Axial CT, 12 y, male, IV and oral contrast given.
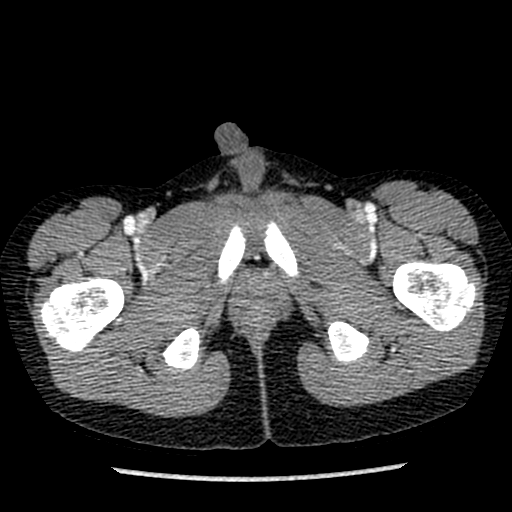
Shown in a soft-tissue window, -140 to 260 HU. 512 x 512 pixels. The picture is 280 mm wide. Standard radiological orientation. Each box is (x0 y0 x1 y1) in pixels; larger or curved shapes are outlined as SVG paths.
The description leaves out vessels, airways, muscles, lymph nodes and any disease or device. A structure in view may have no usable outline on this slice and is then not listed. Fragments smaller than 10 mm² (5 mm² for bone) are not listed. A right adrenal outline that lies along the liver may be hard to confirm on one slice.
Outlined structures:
Right proximal femur: outline M95 279L111 280L119 286L123 295L121 308L81 348L68 349L62 346L47 329L43 316L44 306L57 288Z. Rectum: outline M252 298H261L265 300L269 305V315L267 320L262 325L256 327L249 325L244 317V307L246 303Z. Prostate at outline M252 268H260L268 274L270 279V286L267 291L260 294H255L249 292L246 289L244 285V277L246 272Z. Left proximal femur at outline M410 263L452 264L460 268L471 281L473 295L469 309L452 328L443 331L431 326L396 297L393 288L396 271L400 266Z. The other bones are at outline M190 327L193 328L199 335L197 352L198 356L196 361L191 367L185 369L168 365L165 361L163 353L177 336Z; outline M235 226L240 228L242 236L245 240L244 250L238 264L223 282L218 274V260L220 258L225 243L229 237L230 232Z; outline M272 222L277 226L294 254L297 267V273L295 275H289L271 258L266 250L264 241L266 237L265 232L268 228V225Z; outline M335 321H342L366 336L368 339V344L366 346V351L360 357L347 362L341 361L336 357L331 347L328 334V328Z. Skin surface at outline M225 125L236 126L261 146L299 156L341 175L397 169L445 174L468 186L487 204L510 233V298L485 368L458 408L412 429L351 443L187 451L142 445L89 431L65 419L47 403L22 359L1 298V244L32 206L56 192L97 184L152 186L171 178L205 158L214 147L218 130Z.